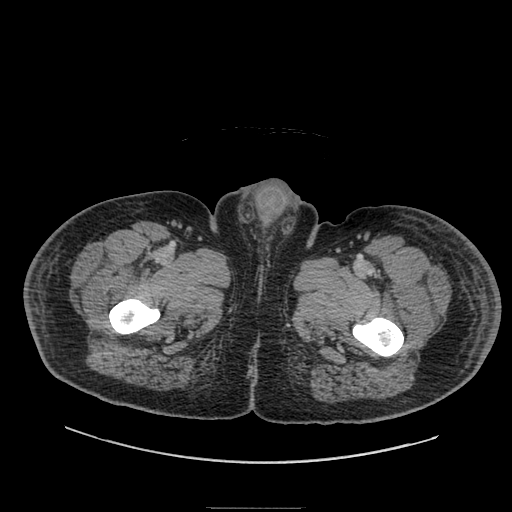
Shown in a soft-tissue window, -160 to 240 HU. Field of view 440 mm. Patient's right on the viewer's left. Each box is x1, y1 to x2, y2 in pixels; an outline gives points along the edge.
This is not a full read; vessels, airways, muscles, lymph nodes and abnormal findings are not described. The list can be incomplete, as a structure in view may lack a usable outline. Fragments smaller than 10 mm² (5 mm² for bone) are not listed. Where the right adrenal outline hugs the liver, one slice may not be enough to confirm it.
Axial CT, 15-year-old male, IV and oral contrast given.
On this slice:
- Gonads (testes): x1=240 y1=185 x2=253 y2=197; x1=288 y1=193 x2=299 y2=211; about 2.0 cm² on this slice
- Skeleton: x1=109 y1=299 x2=159 y2=334; x1=353 y1=317 x2=403 y2=356
- Outer skin contour: outline [269, 178, 287, 184, 327, 222, 339, 222, 351, 212, 367, 206, 407, 206, 443, 219, 467, 237, 489, 265, 501, 301, 497, 334, 477, 372, 459, 389, 429, 407, 393, 419, 355, 425, 276, 423, 252, 413, 230, 419, 160, 415, 99, 399, 68, 385, 48, 370, 28, 325, 23, 292, 26, 273, 35, 254, 60, 224, 99, 202, 157, 190, 183, 192, 212, 206, 229, 192]